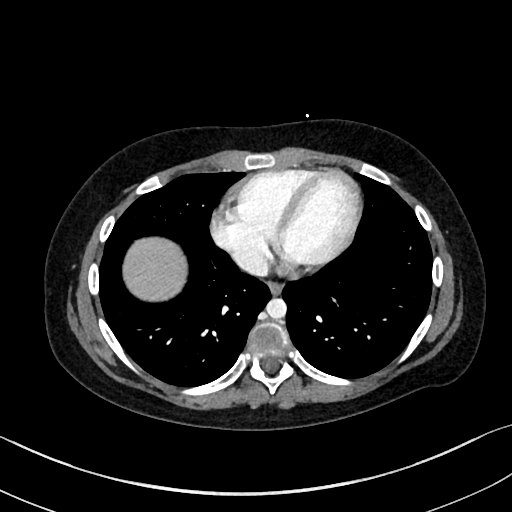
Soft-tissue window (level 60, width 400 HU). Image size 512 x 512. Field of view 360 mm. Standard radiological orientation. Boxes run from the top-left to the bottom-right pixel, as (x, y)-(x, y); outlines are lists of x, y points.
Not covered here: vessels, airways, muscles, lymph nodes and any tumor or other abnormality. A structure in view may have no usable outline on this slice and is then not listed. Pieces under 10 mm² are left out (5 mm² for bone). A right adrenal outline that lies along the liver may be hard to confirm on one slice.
Transverse CT slice, male, 13 years old, contrast given.
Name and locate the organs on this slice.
Right lung: outline (212, 171) (237, 171) (244, 175) (229, 188) (214, 210) (209, 226) (211, 236) (243, 271) (267, 285) (271, 297) (257, 316) (244, 349) (223, 374) (201, 385) (177, 387) (144, 371) (116, 338) (99, 302) (99, 263) (116, 220) (136, 198) (181, 174) with a hole (152, 236) (174, 242) (187, 263) (187, 276) (182, 288) (171, 298) (155, 302) (135, 296) (122, 275) (123, 261) (130, 246) (138, 239)
Liver: outline (154, 235) (163, 236) (176, 243) (185, 256) (188, 268) (186, 282) (181, 291) (174, 297) (159, 302) (144, 301) (133, 295) (127, 289) (122, 276) (122, 263) (130, 245) (136, 240)
Heart: outline (322, 167) (333, 167) (346, 173) (362, 195) (355, 235) (348, 246) (329, 262) (301, 276) (262, 276) (244, 270) (216, 244) (210, 233) (212, 214) (226, 192) (242, 178) (256, 172)
Spinal canal: (261, 355)-(279, 373)
Esophagus: (271, 283)-(280, 294)
Left lung: outline (360, 175) (388, 186) (413, 211) (431, 251) (431, 292) (419, 324) (388, 363) (360, 377) (340, 377) (309, 363) (294, 344) (286, 324) (288, 304) (282, 292) (290, 282) (327, 272) (353, 244) (366, 206) (366, 193) (358, 178) with a hole (317, 313) (324, 320) (320, 324) (315, 320)
Skeleton: (88, 264)-(98, 293); outline (110, 216) (113, 217) (113, 226) (107, 237) (102, 241) (99, 235) (100, 230) (104, 221); outline (101, 319) (104, 321) (117, 340) (132, 368) (127, 365) (117, 355) (106, 341) (99, 327) (99, 321); outline (154, 176) (157, 177) (161, 185) (149, 191) (137, 193) (136, 191) (138, 187); outline (242, 354) (249, 354) (249, 358) (245, 360) (245, 365) (241, 372) (231, 383) (221, 389) (206, 394) (193, 395) (185, 393) (186, 390) (208, 384) (225, 374) (236, 363); (245, 155)-(274, 168); outline (254, 357) (257, 359) (260, 369) (267, 378) (277, 377) (280, 374) (280, 371) (285, 363) (289, 365) (292, 369) (292, 373) (280, 382) (274, 392) (271, 393) (267, 385) (253, 377) (250, 372); outline (296, 351) (308, 364) (315, 369) (330, 376) (346, 380) (348, 383) (343, 385) (330, 384) (320, 381) (307, 374) (289, 354) (290, 352) (295, 353); outline (364, 164) (367, 164) (382, 172) (388, 178) (389, 182) (385, 183) (361, 173) (360, 171); outline (429, 315) (431, 317) (431, 321) (426, 332) (412, 351) (401, 360) (415, 332) (425, 318); outline (417, 206) (420, 206) (427, 214) (431, 223) (431, 227) (429, 229) (426, 229) (418, 219) (416, 215); (432, 258)-(443, 285)
Outer skin contour: outline (317, 119) (360, 122) (402, 138) (431, 162) (450, 187) (475, 238) (485, 276) (483, 328) (477, 350) (467, 368) (449, 383) (420, 389) (356, 415) (317, 425) (269, 431) (214, 429) (156, 419) (101, 398) (71, 376) (57, 360) (48, 340) (44, 317) (44, 268) (60, 218) (94, 171) (125, 146) (169, 130) (196, 126) (270, 126)